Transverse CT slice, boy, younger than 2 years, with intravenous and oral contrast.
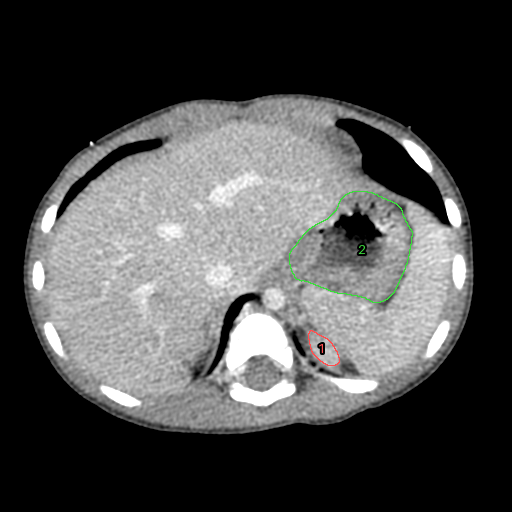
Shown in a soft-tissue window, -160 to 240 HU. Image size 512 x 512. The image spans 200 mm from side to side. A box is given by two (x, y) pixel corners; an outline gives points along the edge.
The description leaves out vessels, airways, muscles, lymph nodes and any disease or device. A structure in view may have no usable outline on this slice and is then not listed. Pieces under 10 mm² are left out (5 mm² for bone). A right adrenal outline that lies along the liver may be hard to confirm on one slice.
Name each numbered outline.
1: left kidney
2: stomach
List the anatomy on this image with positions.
[{"structure": "liver", "location": ["outline (232, 121) (275, 126) (334, 156) (342, 167) (337, 201) (327, 215) (305, 228) (276, 261) (209, 310) (195, 364) (184, 387) (140, 393) (108, 385) (97, 379) (69, 346) (50, 305) (48, 269) (60, 220) (77, 199) (107, 173) (155, 154) (177, 150)"]},
{"structure": "right lung", "location": ["outline (150, 141) (156, 141) (158, 144) (148, 149) (141, 149) (139, 151) (128, 153) (116, 159) (94, 177) (92, 177) (64, 204) (65, 199) (71, 188) (78, 181) (84, 178) (97, 164) (108, 155) (123, 146) (135, 143) (145, 143)", "outline (243, 296) (247, 297) (231, 320) (226, 331) (226, 338) (221, 347) (225, 323) (224, 321) (226, 319) (226, 315) (230, 307) (239, 298)"]},
{"structure": "right adrenal gland", "location": ["(205, 309)-(216, 351)"]},
{"structure": "spinal canal", "location": ["(242, 355)-(279, 390)"]},
{"structure": "stomach", "location": ["outline (352, 191) (372, 192) (396, 203) (412, 231) (405, 269) (394, 292) (380, 302) (301, 281) (294, 277) (290, 268) (289, 253) (302, 235) (326, 219) (340, 199)"]},
{"structure": "left adrenal gland", "location": ["(289, 302)-(302, 325)"]},
{"structure": "spleen", "location": ["outline (409, 202) (432, 216) (447, 240) (450, 267) (445, 299) (435, 327) (411, 360) (385, 371) (363, 373) (353, 365) (337, 336) (329, 331) (318, 331) (304, 306) (302, 292) (311, 285) (333, 294) (359, 298) (379, 308) (386, 306) (396, 293) (410, 260) (414, 230) (406, 216)"]},
{"structure": "left kidney", "location": ["(308, 330)-(339, 365)"]},
{"structure": "left lung", "location": ["outline (342, 120) (361, 122) (383, 132) (399, 144) (435, 184) (443, 202) (446, 220) (443, 221) (418, 201) (390, 189) (370, 176) (364, 169) (362, 151) (357, 142) (339, 125)"]},
{"structure": "bones", "location": ["(32, 261)-(44, 290)", "(41, 205)-(56, 232)", "(44, 322)-(63, 355)", "(101, 386)-(140, 406)", "outline (246, 312) (249, 314) (261, 313) (268, 315) (281, 326) (287, 345) (292, 353) (292, 363) (289, 368) (284, 368) (282, 364) (267, 354) (255, 354) (243, 363) (243, 369) (236, 375) (229, 372) (226, 364) (226, 354) (230, 347) (231, 334) (241, 321) (239, 318) (241, 316) (244, 317)", "outline (282, 380) (285, 380) (288, 383) (293, 384) (295, 388) (294, 391) (290, 395) (277, 399) (267, 405) (255, 405) (248, 402) (238, 401) (230, 395) (230, 391) (233, 388) (232, 385) (236, 382) (244, 387) (263, 392) (270, 389)", "(326, 377)-(377, 393)", "(403, 140)-(432, 171)", "(426, 321)-(449, 357)", "(445, 198)-(460, 226)", "(452, 254)-(465, 288)"]},
{"structure": "skin surface", "location": ["outline (283, 93) (331, 98) (392, 122) (421, 142) (443, 167) (465, 208) (473, 251) (471, 301) (457, 341) (441, 364) (410, 391) (333, 423) (293, 425) (249, 433) (199, 434) (152, 429) (104, 411) (81, 396) (60, 376) (46, 356) (30, 319) (24, 292) (23, 263) (30, 225) (39, 204) (78, 154) (147, 114) (190, 100) (236, 100)"]}]